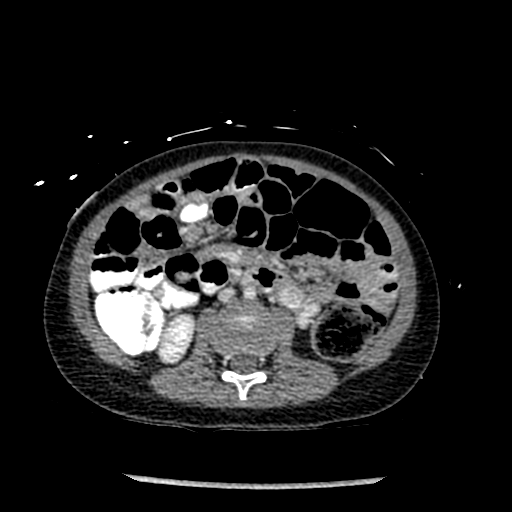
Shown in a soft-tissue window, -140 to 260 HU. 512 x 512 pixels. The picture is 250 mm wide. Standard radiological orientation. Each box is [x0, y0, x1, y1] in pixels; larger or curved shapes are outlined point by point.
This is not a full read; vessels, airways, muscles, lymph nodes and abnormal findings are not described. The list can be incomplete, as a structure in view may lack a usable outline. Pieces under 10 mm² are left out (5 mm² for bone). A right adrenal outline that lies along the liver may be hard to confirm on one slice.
Axial CT image, male, younger than 2 years, with intravenous and oral contrast.
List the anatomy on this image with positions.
Small intestine: outline 232,155 250,156 267,163 279,162 314,172 338,181 363,197 382,222 393,247 399,279 393,312 391,314 388,307 375,298 337,299 322,307 304,330 298,326 292,311 279,304 271,294 262,293 256,285 241,288 229,283 213,295 203,293 196,306 171,316 163,326 155,348 146,352 144,292 135,282 111,285 94,292 88,275 93,243 110,214 127,200 162,181
Large intestine: outline 124,284 135,284 141,289 143,295 145,344 139,354 130,354 117,345 100,327 94,313 94,298 98,293; outline 342,300 374,300 381,303 389,312 389,321 379,337 358,357 346,363 322,357 314,350 310,339 310,327 317,314 330,304
Right kidney: [157, 313, 194, 363]
Spinal canal: [230, 353, 256, 373]
Skeleton: outline 225,371 232,371 240,375 248,375 254,372 262,372 264,373 266,378 262,382 257,382 250,385 245,393 246,398 243,400 239,397 237,385 232,381 226,381 222,378 222,374
Outer skin contour: outline 211,140 288,141 326,150 370,175 406,212 427,248 437,278 439,329 425,371 407,394 391,407 368,417 304,430 171,427 115,415 81,395 62,375 48,346 43,309 52,266 73,214 87,198 134,164 174,146